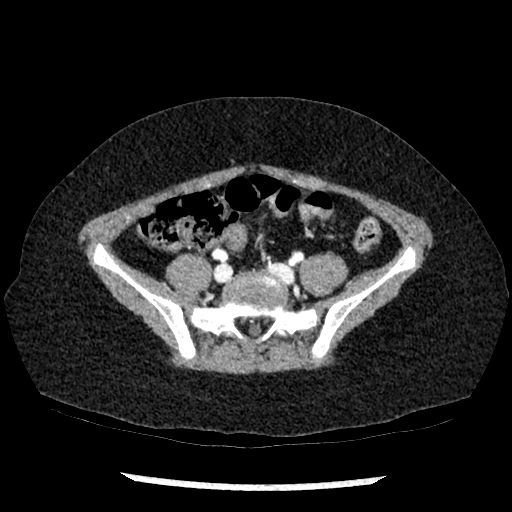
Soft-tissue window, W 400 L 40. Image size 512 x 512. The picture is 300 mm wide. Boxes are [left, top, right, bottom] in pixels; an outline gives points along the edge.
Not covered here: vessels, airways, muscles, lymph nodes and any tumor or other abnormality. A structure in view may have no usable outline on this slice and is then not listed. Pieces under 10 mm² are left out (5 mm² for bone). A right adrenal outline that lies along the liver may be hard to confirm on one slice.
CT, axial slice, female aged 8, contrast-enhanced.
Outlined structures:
[{"structure": "large intestine", "location": ["outline 199,189 214,191 229,208 242,215 239,221 248,228 248,244 243,251 231,251 222,241 204,251 189,248 171,251 154,247 140,237 136,224 142,211 165,198", "[268, 183, 301, 217]", "[352, 215, 382, 254]"], "area": "24.3 cm²"},
{"structure": "small intestine", "location": ["[222, 173, 284, 212]", "[298, 189, 335, 223]"], "area": "9.5 cm²"},
{"structure": "bones", "location": ["outline 98,244 103,247 121,270 136,283 150,293 170,300 179,306 195,351 192,357 186,358 181,354 172,330 160,311 152,303 118,273 94,262 94,253", "outline 228,303 248,305 258,311 263,309 271,311 280,307 285,312 295,314 313,309 317,317 315,324 306,329 297,329 292,333 285,329 282,334 274,330 265,339 262,338 276,319 268,314 238,315 234,317 232,321 241,335 240,338 233,332 221,331 216,334 210,330 204,330 193,323 191,316 194,308 215,309 223,307", "outline 409,247 415,253 414,266 395,273 365,296 347,313 334,332 329,342 329,347 325,353 321,357 315,356 312,352 312,348 320,335 329,309 335,303 358,294 373,285 394,266"]},
{"structure": "skin surface", "location": ["outline 227,96 304,98 363,114 414,148 471,205 499,253 509,285 509,297 489,358 467,395 452,403 417,411 380,425 299,438 275,438 138,427 62,404 39,389 20,353 5,304 6,292 18,271 26,232 37,209 66,175 125,126 166,108"]}]